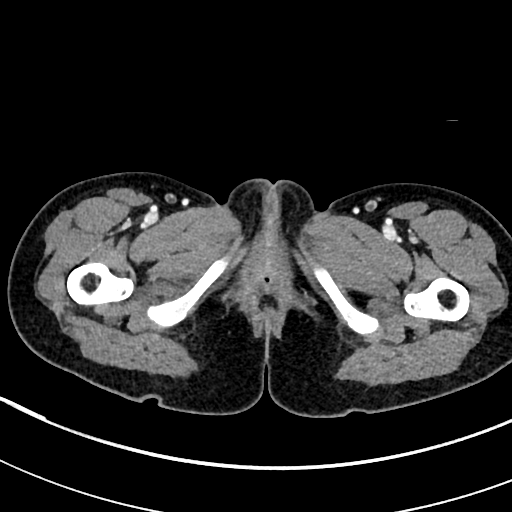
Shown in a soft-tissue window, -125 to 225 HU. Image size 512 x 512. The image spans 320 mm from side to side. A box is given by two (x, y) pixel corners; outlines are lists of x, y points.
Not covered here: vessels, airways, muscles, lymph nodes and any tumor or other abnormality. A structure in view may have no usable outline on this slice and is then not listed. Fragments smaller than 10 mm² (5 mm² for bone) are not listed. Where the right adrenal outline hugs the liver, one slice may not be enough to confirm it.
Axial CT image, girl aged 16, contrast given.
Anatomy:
[{"structure": "right proximal femur", "location": ["(67, 263)-(132, 304)"]},
{"structure": "left proximal femur", "location": ["(404, 278)-(469, 320)"]},
{"structure": "other bones", "location": ["outline (218, 260) (226, 263) (222, 271) (194, 302) (185, 313) (183, 318) (171, 325) (165, 326) (150, 318) (148, 315) (148, 310) (150, 307) (159, 306) (166, 302) (173, 301) (186, 294) (212, 264)", "outline (317, 270) (324, 270) (327, 272) (340, 293) (352, 307) (359, 312) (374, 318) (377, 321) (377, 327) (373, 331) (368, 333) (360, 333) (348, 324) (348, 322) (344, 318) (334, 301) (319, 281) (316, 275)"]},
{"structure": "skin surface", "location": ["outline (118, 172) (161, 174) (215, 198) (226, 196) (247, 180) (288, 180) (301, 186) (321, 206) (365, 188) (394, 182) (428, 184) (462, 194) (482, 206) (511, 234) (510, 366) (470, 387) (424, 403) (380, 413) (355, 412) (341, 417) (298, 415) (267, 398) (230, 415) (197, 415) (173, 411) (148, 401) (131, 401) (95, 387) (47, 363) (22, 340) (8, 307) (8, 274) (24, 231) (51, 198) (77, 182)"]}]